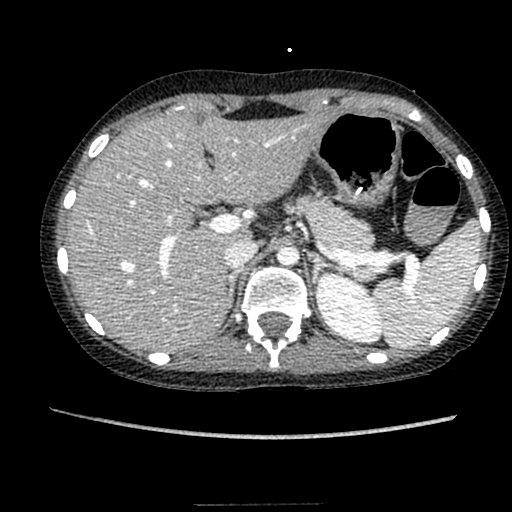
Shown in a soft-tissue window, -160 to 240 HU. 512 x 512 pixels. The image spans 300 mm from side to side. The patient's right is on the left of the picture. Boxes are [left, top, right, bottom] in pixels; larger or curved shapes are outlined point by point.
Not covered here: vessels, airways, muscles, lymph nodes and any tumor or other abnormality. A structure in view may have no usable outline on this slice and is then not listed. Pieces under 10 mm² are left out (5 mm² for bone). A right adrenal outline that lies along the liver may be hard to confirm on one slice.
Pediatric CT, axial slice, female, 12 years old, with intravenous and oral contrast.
On this slice:
Spinal canal: [259, 312, 289, 336]
Liver: outline 334,108 339,110 318,133 290,189 256,208 251,225 256,231 258,249 250,259 228,272 225,314 212,338 182,352 154,352 116,337 87,308 78,294 70,269 67,251 69,226 82,180 96,157 115,136 139,122 170,114 260,120
Spleen: outline 473,217 480,225 480,247 475,274 462,305 445,325 428,338 406,349 390,347 384,335 374,288 387,279 398,279 410,272 445,238
Stomach: outline 346,111 380,114 397,123 397,168 387,194 373,209 357,207 342,198 333,178 316,158 316,145 323,130 336,116
Pancreas: outline 304,195 321,198 369,224 374,233 372,248 366,252 350,252 330,249 323,245 313,234 308,220 299,215 291,205 293,201; [349, 269, 380, 281]
Large intestine: outline 401,126 414,129 439,149 450,168 457,174 461,185 459,199 446,227 431,244 414,243 405,230 406,213 416,182 407,179 402,173
Left adrenal gland: outline 307,250 312,250 321,257 334,264 340,269 340,271 338,272 327,267 318,274 315,281 313,282 313,263 306,254
Left kidney: outline 326,272 348,278 370,293 377,305 380,318 381,336 377,341 364,343 346,339 334,332 326,323 318,308 316,292 318,280
Bones: [58, 249, 67, 271]; [64, 191, 75, 207]; [86, 314, 102, 333]; [89, 135, 107, 156]; [150, 353, 168, 364]; outline 265,268 289,270 301,279 305,287 309,314 301,317 300,331 293,340 286,335 292,320 281,311 265,311 258,316 257,323 263,333 259,340 256,340 248,331 248,318 242,307 246,289 252,274; [263, 340, 285, 367]; [368, 353, 385, 363]; [410, 111, 419, 119]; [431, 328, 447, 344]; [456, 156, 471, 177]; [474, 265, 485, 289]; [480, 209, 489, 230]
Skin surface: outline 200,68 242,73 333,68 373,74 412,90 455,129 487,169 510,215 510,272 493,314 470,345 434,371 387,383 361,385 347,382 333,389 300,389 264,383 242,391 188,391 149,385 117,375 78,344 54,306 40,260 40,224 50,189 84,135 121,98 161,76